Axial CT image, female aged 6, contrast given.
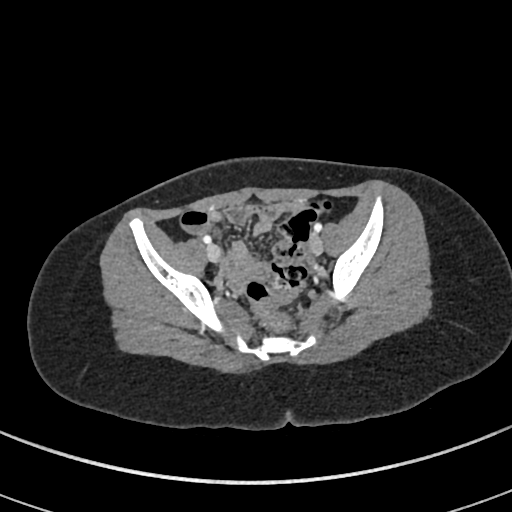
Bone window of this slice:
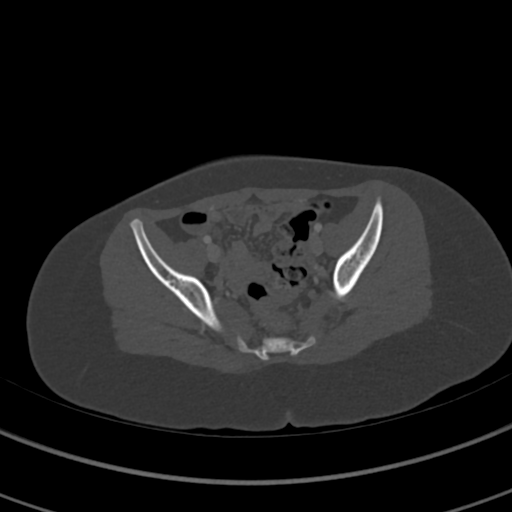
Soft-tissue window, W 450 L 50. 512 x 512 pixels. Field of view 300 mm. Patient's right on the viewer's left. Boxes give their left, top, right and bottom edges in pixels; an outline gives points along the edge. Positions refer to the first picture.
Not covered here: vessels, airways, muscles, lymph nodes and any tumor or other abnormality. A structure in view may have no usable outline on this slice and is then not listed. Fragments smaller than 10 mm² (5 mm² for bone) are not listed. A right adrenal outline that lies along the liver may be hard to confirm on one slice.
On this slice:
| Organ or tissue | Where |
|---|---|
| Small intestine | outline (280, 201) (298, 201) (303, 203) (289, 212) (282, 213) (273, 222) (270, 231) (261, 233) (255, 238) (252, 237) (252, 231) (254, 224) (259, 220) (256, 213) (253, 213) (247, 219) (243, 227) (230, 224) (226, 219) (217, 221) (216, 224) (223, 234) (219, 239) (214, 239) (210, 232) (192, 235) (182, 229) (178, 220) (180, 214) (186, 210) (214, 210) (243, 204) (267, 204); left=224, top=240, right=266, bottom=295 |
| Large intestine | outline (319, 198) (330, 199) (334, 207) (322, 213) (313, 226) (304, 259) (309, 271) (307, 284) (291, 302) (279, 307) (291, 315) (295, 328) (281, 335) (270, 334) (256, 323) (248, 309) (244, 292) (246, 284) (249, 281) (261, 284) (266, 282) (267, 264) (272, 259) (270, 249) (280, 238) (276, 231) (278, 223) (298, 208) |
| Skeleton | outline (135, 218) (142, 222) (145, 234) (152, 247) (168, 265) (179, 272) (196, 277) (201, 282) (212, 301) (221, 330) (213, 329) (206, 324) (203, 326) (202, 321) (150, 271) (140, 253) (129, 224); outline (238, 336) (251, 350) (260, 348) (263, 345) (263, 341) (265, 338) (286, 338) (296, 343) (304, 343) (312, 336) (315, 339) (315, 342) (308, 347) (300, 350) (295, 355) (292, 355) (288, 350) (276, 352) (268, 351) (266, 353) (268, 359) (264, 360) (253, 352) (241, 351) (239, 349) (237, 341); outline (378, 197) (383, 210) (383, 220) (377, 247) (355, 285) (342, 300) (338, 299) (331, 294) (334, 292) (333, 272) (336, 262) (364, 230) |
| Outer skin contour | outline (243, 155) (292, 156) (399, 167) (420, 172) (450, 187) (483, 218) (510, 257) (510, 348) (483, 371) (411, 409) (339, 425) (283, 427) (270, 431) (175, 429) (94, 411) (56, 393) (34, 365) (27, 332) (30, 294) (53, 248) (89, 218) (143, 190) (196, 166) |